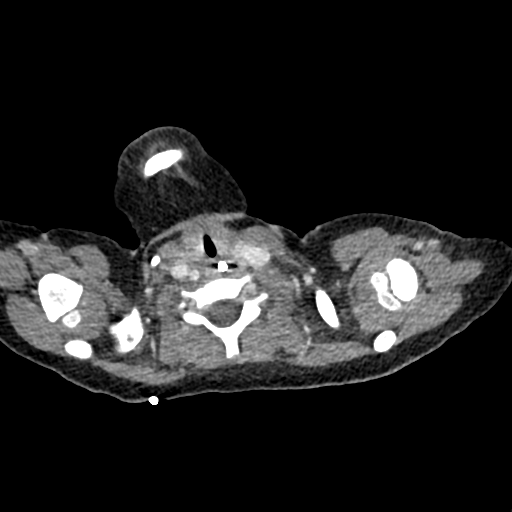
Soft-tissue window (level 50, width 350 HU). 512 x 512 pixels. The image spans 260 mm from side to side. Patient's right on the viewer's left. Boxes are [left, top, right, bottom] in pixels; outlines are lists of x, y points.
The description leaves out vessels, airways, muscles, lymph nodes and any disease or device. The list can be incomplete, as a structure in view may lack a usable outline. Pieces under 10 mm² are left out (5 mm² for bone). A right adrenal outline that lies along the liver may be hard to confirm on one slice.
Pediatric CT, axial slice, male aged 3, with contrast.
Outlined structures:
[{"structure": "spinal canal", "location": ["[204, 299, 242, 326]"]},
{"structure": "esophagus", "location": ["[204, 260, 246, 273]"], "area": "1.3 cm²"},
{"structure": "bones", "location": ["[38, 273, 82, 321]", "[63, 311, 79, 327]", "[65, 340, 91, 357]", "[112, 309, 142, 351]", "outline 168,150 178,150 180,152 180,157 167,167 162,168 150,175 146,175 144,169 147,161 156,154", "outline 243,277 248,277 249,280 241,286 235,297 217,299 201,307 197,306 196,301 192,297 185,296 182,294 183,291 194,292 216,279 240,279", "outline 263,293 266,294 266,297 257,304 259,308 259,313 238,334 236,338 238,352 230,357 227,356 226,346 219,336 216,335 204,324 190,323 186,321 183,316 187,312 193,312 202,315 216,327 229,327 240,317 244,302 246,300 255,299", "outline 318,290 323,291 327,295 334,308 338,321 338,324 335,327 330,325 322,317 318,310 316,303 316,293", "outline 376,272 382,273 387,278 386,290 399,303 399,307 396,309 390,309 379,302 378,292 371,281 372,276", "[374, 330, 395, 351]", "[386, 258, 417, 301]"]},
{"structure": "skin surface", "location": ["outline 166,126 191,133 232,175 252,211 286,228 302,231 339,216 372,212 419,220 459,234 508,242 511,253 510,290 462,331 398,371 369,381 309,389 205,393 156,402 130,402 75,385 2,346 1,219 43,228 85,230 125,240 130,229 114,198 118,161 134,139 149,130"]}]